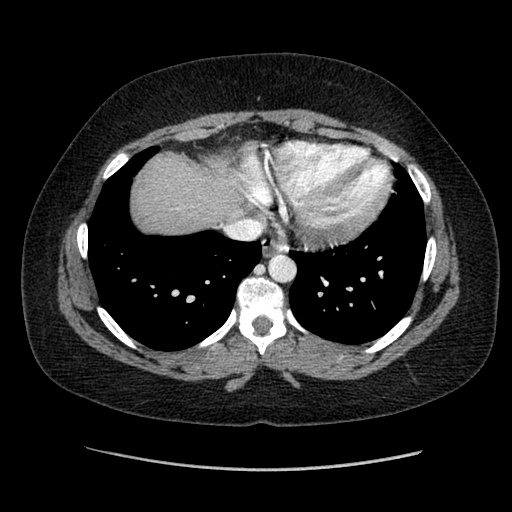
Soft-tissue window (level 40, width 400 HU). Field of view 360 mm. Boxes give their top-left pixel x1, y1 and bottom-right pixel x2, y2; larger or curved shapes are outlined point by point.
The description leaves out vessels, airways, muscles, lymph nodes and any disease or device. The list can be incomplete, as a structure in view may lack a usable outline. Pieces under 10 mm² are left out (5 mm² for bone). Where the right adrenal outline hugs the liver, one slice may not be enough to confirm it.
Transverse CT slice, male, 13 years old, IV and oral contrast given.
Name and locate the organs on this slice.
[{"structure": "right lung", "location": ["outline [151, 148, 155, 152, 129, 177, 127, 217, 138, 234, 153, 238, 181, 238, 214, 232, 236, 242, 257, 242, 261, 250, 259, 260, 239, 280, 225, 320, 201, 340, 180, 349, 156, 349, 126, 331, 100, 300, 88, 257, 88, 227, 106, 181, 137, 154] with a hole [175, 287, 180, 294, 173, 298, 169, 293] with a hole [189, 293, 196, 296, 191, 304, 185, 302]"]},
{"structure": "liver", "location": ["outline [161, 155, 198, 170, 232, 167, 235, 188, 245, 214, 186, 233, 152, 233, 139, 228, 131, 212, 134, 181, 152, 158]"]},
{"structure": "heart", "location": ["outline [274, 137, 350, 142, 380, 153, 392, 169, 391, 189, 380, 212, 353, 238, 321, 249, 295, 247, 266, 231, 242, 200, 236, 170, 240, 155, 248, 144]"]},
{"structure": "vertebral canal", "location": ["x1=253 y1=316 x2=271 y2=331"]},
{"structure": "esophagus", "location": ["x1=262 y1=237 x2=279 y2=257"]},
{"structure": "left lung", "location": ["outline [398, 166, 405, 171, 421, 199, 425, 228, 423, 262, 411, 302, 400, 318, 374, 339, 359, 343, 327, 339, 305, 327, 292, 310, 290, 289, 298, 274, 298, 264, 292, 253, 330, 252, 334, 256, 337, 248, 358, 239, 379, 219, 392, 196, 398, 194] with a hole [379, 269, 384, 271, 382, 280, 377, 277] with a hole [321, 275, 330, 282, 326, 288, 319, 281] with a hole [346, 285, 351, 285, 354, 290, 347, 292, 344, 289]"]},
{"structure": "bone", "location": ["x1=77 y1=225 x2=87 y2=257", "outline [98, 308, 103, 309, 110, 316, 131, 341, 134, 347, 122, 341, 108, 328, 100, 317]", "outline [120, 154, 124, 154, 127, 160, 110, 175, 104, 177, 104, 173, 107, 167]", "outline [233, 310, 235, 312, 235, 321, 227, 331, 213, 343, 204, 346, 201, 345, 201, 343, 204, 340, 224, 325]", "x1=238 y1=278 x2=285 y2=353", "outline [288, 310, 303, 331, 290, 322, 287, 315]", "outline [405, 318, 409, 318, 410, 321, 406, 328, 394, 340, 375, 351, 366, 351]", "outline [409, 164, 415, 166, 427, 182, 430, 192, 429, 201, 427, 203, 423, 199, 410, 175, 408, 169]", "x1=423 y1=239 x2=436 y2=279"]},
{"structure": "body surface (skin)", "location": ["outline [266, 52, 334, 58, 381, 76, 421, 109, 465, 164, 489, 208, 499, 254, 497, 319, 486, 360, 467, 382, 439, 399, 390, 417, 327, 427, 289, 429, 254, 425, 226, 429, 163, 423, 123, 415, 67, 393, 48, 377, 36, 361, 28, 341, 22, 309, 20, 278, 24, 237, 30, 214, 46, 180, 92, 114, 128, 82, 149, 72, 192, 60]"]}]